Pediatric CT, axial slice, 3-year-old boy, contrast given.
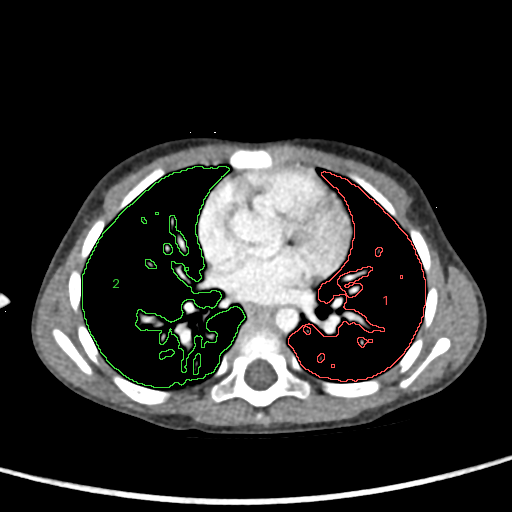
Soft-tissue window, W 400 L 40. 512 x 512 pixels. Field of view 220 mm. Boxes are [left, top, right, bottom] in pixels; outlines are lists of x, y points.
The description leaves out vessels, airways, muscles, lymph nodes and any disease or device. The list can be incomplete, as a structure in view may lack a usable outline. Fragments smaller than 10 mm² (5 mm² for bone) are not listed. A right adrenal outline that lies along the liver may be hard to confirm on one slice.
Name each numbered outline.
1: left lung
2: right lung
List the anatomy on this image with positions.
The spinal canal is at [246, 363, 273, 387]. Right lung: outline 194,166 226,166 229,170 209,190 197,216 195,233 204,264 199,271 201,278 195,281 189,277 181,263 172,261 171,267 194,293 216,290 221,297 212,308 199,307 192,299 187,299 181,305 181,317 171,322 139,309 135,324 141,330 161,330 161,344 170,328 177,337 178,347 183,350 181,370 184,372 186,358 195,345 194,337 202,337 202,347 206,341 216,340 217,334 206,328 209,318 233,306 239,307 245,317 231,344 220,354 213,372 203,378 187,379 181,385 175,382 169,387 153,387 129,379 100,352 84,318 82,274 98,239 127,206 161,178 with a hole 171,215 176,220 176,229 186,241 188,252 185,255 169,231. The left lung is at outline 323,171 358,186 395,221 411,241 425,279 423,316 409,346 384,371 356,381 319,377 300,364 288,344 289,336 308,323 324,336 335,336 343,321 359,324 369,332 384,330 370,324 357,311 345,309 344,294 334,295 327,303 318,299 321,284 328,281 348,259 354,237 348,206 338,190 321,175 with a hole 368,266 372,268 368,274 353,282 362,288 349,297 337,280 345,273. Heart: outline 266,170 289,172 322,182 341,202 350,225 350,239 341,262 304,296 289,303 262,303 221,287 213,276 198,232 204,206 216,186 234,176. Esophagus: [244, 302, 277, 323]. The bones are at outline 54,330 59,330 67,337 89,367 91,372 90,373 86,373 83,371 77,363 60,346 54,336; [69, 272, 80, 309]; [78, 327, 97, 361]; [82, 221, 103, 256]; outline 117,377 137,386 163,392 166,395 163,398 163,400 159,403 147,404 136,401 119,387 115,381 115,378; outline 156,170 161,170 163,173 129,202 122,206 124,198 144,179; outline 263,332 267,338 275,338 277,341 276,352 284,358 287,371 295,379 308,386 306,396 281,395 266,405 254,405 239,396 216,401 212,397 212,390 215,386 220,386 232,373 234,361 244,354 242,351 244,340 249,341 258,333 with a hole 259,356 267,359 278,375 278,380 263,391 253,390 243,380 246,365; [231, 151, 271, 169]; [326, 382, 377, 397]; outline 355,178 363,180 369,184 390,203 394,212 391,213 386,209; outline 443,337 449,340 449,347 443,353 433,358 408,385 402,387 400,384 404,380 409,378 419,368 431,353 437,341; [400, 340, 421, 371]; [411, 231, 430, 269]; [425, 288, 437, 325]. The skin surface is at outline 200,137 242,141 291,137 332,139 375,151 407,171 423,191 483,299 485,332 468,366 440,391 374,421 352,427 278,436 222,435 161,427 95,403 61,382 38,355 31,324 42,280 62,238 89,193 116,165 157,144.